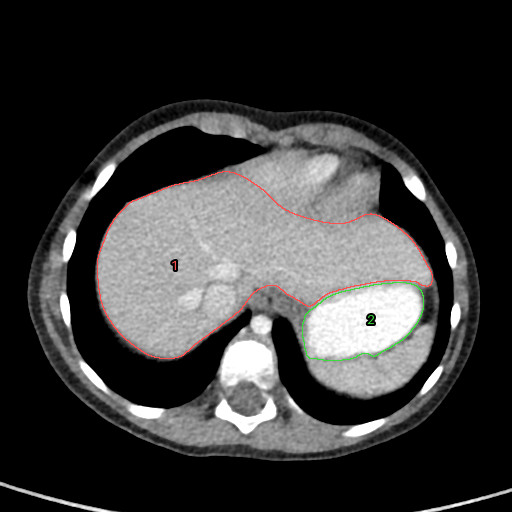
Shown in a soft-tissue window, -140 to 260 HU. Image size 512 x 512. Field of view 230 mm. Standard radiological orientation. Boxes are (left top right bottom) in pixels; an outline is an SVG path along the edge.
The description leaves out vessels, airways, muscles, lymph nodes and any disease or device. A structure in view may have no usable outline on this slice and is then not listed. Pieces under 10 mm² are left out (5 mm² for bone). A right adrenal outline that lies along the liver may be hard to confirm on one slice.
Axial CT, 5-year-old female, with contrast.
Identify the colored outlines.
1: liver
2: stomach
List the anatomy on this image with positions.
Right lung: outline M186 127L211 136L244 140L260 151L241 161L167 183L122 204L104 228L93 261L91 282L99 324L113 345L123 353L151 366L167 367L193 358L240 317L245 314L248 317L223 347L212 377L199 393L169 407L144 405L114 390L80 352L72 327L68 265L76 246L78 229L90 203L117 168L148 142Z
Left lung: outline M386 165L399 175L405 188L425 207L443 243L451 273L447 342L433 370L400 407L368 421L332 423L308 412L282 380L274 341L276 322H285L289 328L301 366L312 384L325 396L354 405L376 402L406 388L430 360L438 335L442 300L430 256L408 227L386 216L382 209L380 192Z
Heart: outline M280 149L336 153L371 164L379 172L376 203L346 221L318 219L283 206L259 183L233 169Z
Esophagus: outline M267 287L275 289L280 294L281 302L279 306L274 310L264 311L256 306L254 301V295Z
Liver: outline M222 171L247 178L283 208L307 218L344 223L371 213L387 219L415 243L431 271V284L425 286L409 280L371 282L330 292L310 306L275 285H267L255 291L238 312L183 355L159 358L144 353L117 331L100 300L97 258L106 232L116 215L132 200Z
Spleen: outline M425 324L433 326L427 355L406 382L387 392L364 397L339 391L321 382L310 368L311 360L339 362L353 360L363 355L375 358L411 337L417 328Z
Stomach: outline M392 282L414 284L423 295L421 315L402 340L375 356L362 353L350 359L323 360L306 355L302 323L310 309L341 291Z
Bones: (60 294 69 323); (63 231 75 260); outline M81 362L86 364L97 375L103 383L105 390L98 387L84 373L80 366Z; outline M111 164L113 165V171L110 176L99 189L88 197V194L92 190L100 173Z; (129 405 162 418); outline M269 398L275 406L274 416L270 419L260 422L252 430L246 433L241 431L234 423L222 419L216 415V408L221 401L224 400L234 412L242 416H254L262 411Z; outline M243 340H253L264 345L271 351L273 370L271 373L259 377V380L266 384V387L264 388L246 378H241L232 385H228L222 379V363L226 352L231 345Z; (346 420 383 436); (405 176 425 199); (422 367 441 393); (446 242 456 267); (450 304 459 326)
Skin surface: outline M187 100H224L274 110H323L348 114L391 134L425 169L469 243L478 277L479 318L473 344L455 382L435 409L417 425L378 445L324 461L186 455L151 444L109 422L79 399L55 372L40 345L28 308V276L38 241L69 188L116 135L155 109Z